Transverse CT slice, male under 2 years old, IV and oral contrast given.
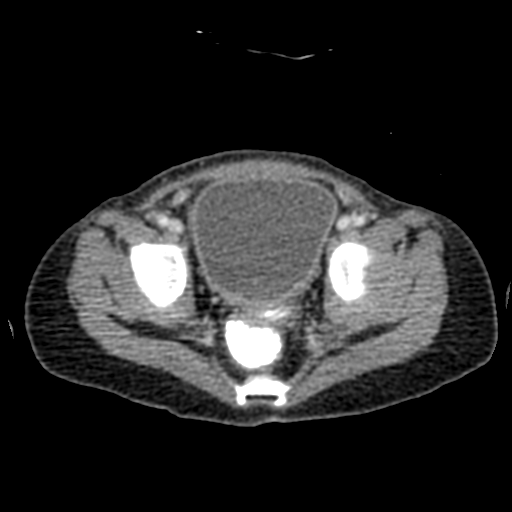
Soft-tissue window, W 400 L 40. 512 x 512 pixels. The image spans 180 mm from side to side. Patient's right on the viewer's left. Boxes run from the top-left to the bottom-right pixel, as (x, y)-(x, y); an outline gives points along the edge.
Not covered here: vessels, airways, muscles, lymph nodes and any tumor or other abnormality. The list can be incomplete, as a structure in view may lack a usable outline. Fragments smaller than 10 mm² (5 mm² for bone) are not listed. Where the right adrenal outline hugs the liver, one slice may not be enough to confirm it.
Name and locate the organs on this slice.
Urinary bladder: outline (263, 175) (294, 176) (315, 182) (333, 193) (338, 208) (317, 270) (300, 293) (272, 306) (240, 305) (222, 299) (207, 284) (192, 241) (191, 212) (196, 196) (208, 183) (228, 177). Rectum: outline (238, 308) (251, 309) (284, 327) (283, 353) (272, 368) (252, 373) (240, 373) (232, 367) (228, 360) (222, 344) (220, 325) (228, 311). Large intestine at (259, 299)-(300, 326). Bones at outline (142, 243) (174, 245) (181, 249) (186, 268) (185, 285) (182, 292) (164, 307) (159, 307) (153, 303) (142, 291) (135, 278) (130, 259) (131, 249); outline (256, 377) (265, 377) (274, 381) (278, 381) (288, 386) (288, 389) (284, 393) (284, 403) (276, 405) (274, 402) (279, 397) (276, 394) (269, 393) (249, 393) (245, 395) (244, 403) (238, 403) (236, 398) (237, 393) (235, 387) (243, 386); (329, 242)-(370, 301). Skin surface: outline (235, 148) (282, 149) (316, 156) (397, 198) (438, 212) (455, 222) (481, 255) (495, 293) (496, 333) (483, 362) (469, 373) (429, 393) (382, 409) (337, 418) (248, 426) (181, 417) (68, 381) (49, 371) (37, 358) (28, 338) (24, 303) (32, 274) (51, 243) (102, 202) (157, 173) (199, 156).